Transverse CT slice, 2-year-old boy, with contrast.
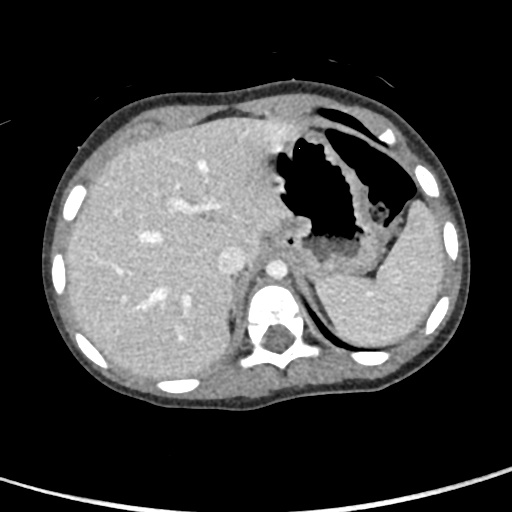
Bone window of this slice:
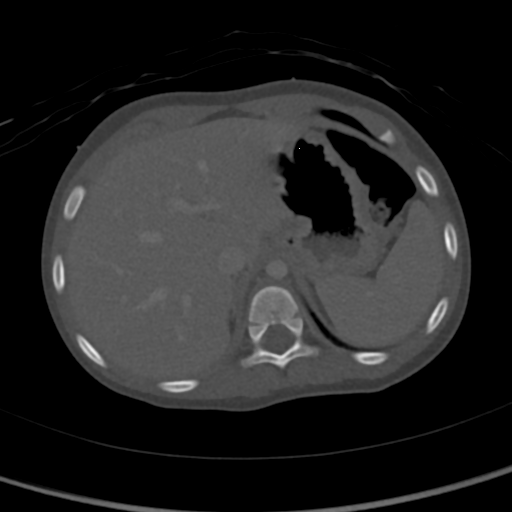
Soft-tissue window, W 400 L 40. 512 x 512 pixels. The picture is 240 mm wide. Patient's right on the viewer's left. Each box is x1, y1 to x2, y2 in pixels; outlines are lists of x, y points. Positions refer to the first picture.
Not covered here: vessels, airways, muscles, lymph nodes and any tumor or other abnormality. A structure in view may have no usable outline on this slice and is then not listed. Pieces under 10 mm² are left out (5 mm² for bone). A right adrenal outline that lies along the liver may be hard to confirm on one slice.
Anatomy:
- Liver: outline [231, 118, 253, 118, 301, 127, 281, 145, 265, 148, 259, 159, 263, 189, 286, 224, 268, 241, 257, 258, 236, 276, 227, 310, 227, 343, 214, 362, 180, 376, 160, 377, 134, 372, 106, 354, 91, 339, 76, 315, 68, 273, 76, 222, 94, 181, 121, 153, 168, 132]
- Right adrenal gland: x1=231 y1=284 x2=238 y2=322
- Stomach: outline [301, 131, 317, 134, 359, 189, 362, 220, 378, 239, 376, 257, 363, 269, 334, 273, 309, 267, 296, 251, 298, 240, 294, 229, 264, 187, 260, 171, 264, 151, 284, 145]
- Spinal canal: x1=262 y1=326 x2=293 y2=352
- Esophagus: x1=276 y1=229 x2=297 y2=248
- Spleen: outline [414, 200, 426, 205, 439, 230, 444, 267, 437, 296, 417, 328, 400, 341, 365, 344, 349, 339, 332, 323, 318, 297, 315, 283, 326, 275, 373, 279, 402, 233]
- Large intestine: outline [325, 126, 352, 132, 381, 147, 397, 158, 417, 182, 419, 192, 409, 201, 403, 214, 404, 222, 385, 246, 382, 246, 378, 234, 364, 219, 359, 183, 323, 139, 321, 132]
- Left lung: x1=322 y1=111 x2=365 y2=131
- Bones: x1=52 y1=255 x2=65 y2=292; x1=63 y1=186 x2=85 y2=219; x1=76 y1=334 x2=106 y2=367; x1=158 y1=379 x2=198 y2=393; outline [271, 285, 282, 287, 291, 294, 298, 306, 298, 310, 293, 316, 295, 318, 299, 316, 302, 320, 301, 342, 316, 348, 317, 353, 296, 357, 283, 367, 269, 362, 244, 366, 241, 363, 242, 360, 249, 357, 256, 347, 248, 330, 251, 323, 248, 320, 250, 304, 259, 290] with a hole [278, 322, 296, 336, 294, 343, 281, 354, 265, 350, 259, 345, 267, 327]; x1=352 y1=352 x2=387 y2=365; x1=379 y1=129 x2=394 y2=143; x1=415 y1=166 x2=438 y2=196; x1=426 y1=297 x2=448 y2=333; x1=443 y1=222 x2=458 y2=259
- Skin surface: outline [280, 80, 321, 82, 376, 100, 396, 112, 433, 151, 459, 201, 469, 242, 469, 289, 457, 328, 430, 361, 400, 381, 374, 391, 313, 395, 232, 411, 164, 407, 108, 387, 72, 354, 56, 326, 44, 291, 44, 228, 52, 198, 66, 167, 94, 129, 131, 102, 168, 92, 216, 93]